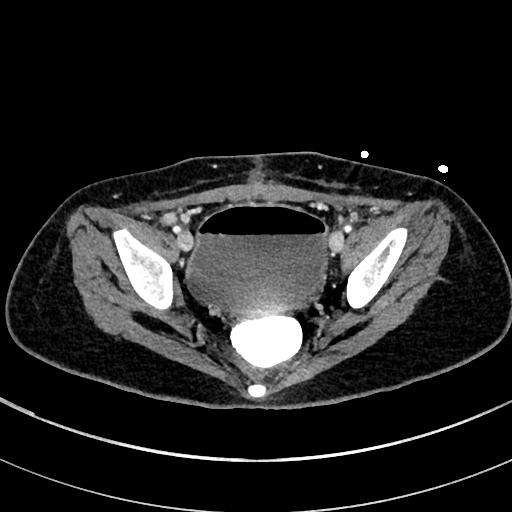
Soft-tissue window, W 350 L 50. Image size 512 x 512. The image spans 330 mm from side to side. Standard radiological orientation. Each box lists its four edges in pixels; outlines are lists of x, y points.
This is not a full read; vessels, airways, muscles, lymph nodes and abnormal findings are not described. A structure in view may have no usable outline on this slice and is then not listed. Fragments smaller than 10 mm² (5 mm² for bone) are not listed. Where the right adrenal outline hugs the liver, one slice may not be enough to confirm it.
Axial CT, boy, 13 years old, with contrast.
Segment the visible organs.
| Structure | Location |
|---|---|
| Bladder | outline (248, 203) (296, 207) (317, 216) (327, 226) (327, 263) (323, 280) (314, 294) (294, 309) (273, 313) (225, 310) (202, 303) (187, 286) (186, 265) (196, 244) (197, 227) (217, 210); area 55.1 cm² |
| Rectum | outline (270, 315) (284, 315) (296, 320) (301, 328) (301, 342) (297, 351) (282, 361) (269, 366) (255, 365) (238, 353) (230, 340) (230, 332) (238, 322); area 12.2 cm² |
| Bone | outline (123, 229) (169, 264) (172, 272) (172, 300) (166, 308) (160, 309) (148, 303) (131, 284) (114, 239) (114, 233); left=248, top=384, right=265, bottom=397; outline (398, 228) (405, 229) (406, 238) (399, 257) (386, 280) (375, 295) (364, 305) (356, 308) (351, 306) (348, 302) (346, 292) (350, 274) (391, 231) |
| Body surface (skin) | outline (302, 151) (436, 178) (462, 198) (485, 225) (510, 265) (510, 331) (483, 355) (441, 375) (335, 405) (297, 410) (214, 410) (143, 397) (48, 365) (27, 353) (11, 336) (3, 306) (16, 267) (37, 232) (76, 191) (107, 178) (152, 170) (199, 156) |